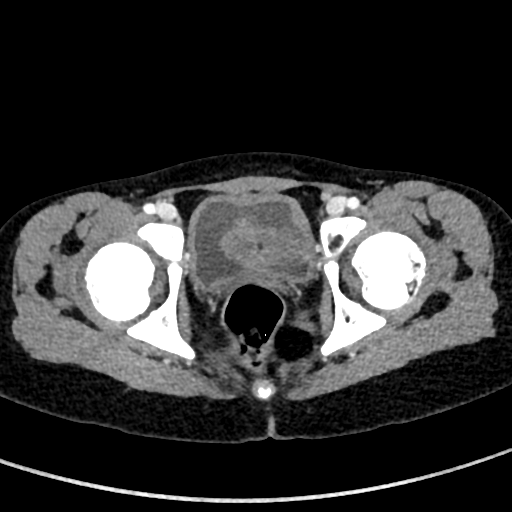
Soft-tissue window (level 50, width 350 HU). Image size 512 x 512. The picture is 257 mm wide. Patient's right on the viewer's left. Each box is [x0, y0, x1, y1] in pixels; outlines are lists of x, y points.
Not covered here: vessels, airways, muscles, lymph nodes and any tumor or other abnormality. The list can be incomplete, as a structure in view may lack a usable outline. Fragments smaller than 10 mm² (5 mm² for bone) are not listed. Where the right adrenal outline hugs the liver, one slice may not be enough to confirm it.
Axial CT, female, 9 years old, contrast given.
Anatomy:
Right femoral head at outline 120,242 132,244 144,251 154,270 147,291 149,298 147,307 129,319 111,319 99,312 90,297 85,278 86,267 91,258 102,247. Urinary bladder: outline 240,194 289,196 303,210 313,241 306,245 279,229 240,215 220,236 217,242 219,250 243,268 260,273 295,270 315,259 315,272 310,283 250,276 218,291 208,291 196,285 189,271 190,250 187,244 192,212 208,196. The small intestine is at outline 239,217 245,217 273,228 305,246 313,244 314,257 304,265 281,271 255,271 240,265 219,247 221,237; [248, 277, 292, 296]. Rectum at outline 245,281 259,282 272,288 281,296 285,304 284,316 270,341 267,362 259,373 247,369 234,355 222,322 222,308 228,293 235,285. The left femoral head is at outline 387,231 399,232 409,237 419,246 425,259 423,277 415,296 407,303 394,308 376,307 362,297 362,279 352,264 358,247 366,238. The other bones are at outline 148,223 169,224 182,231 182,253 177,262 182,272 175,313 179,335 193,351 194,356 191,359 132,337 127,332 128,328 159,308 170,292 167,269 172,261 158,254 147,240 137,234 138,230; [258, 387, 270, 397]; outline 348,216 354,216 363,220 366,223 364,227 352,237 340,251 338,250 344,241 343,236 338,233 334,235 329,233 327,235 327,248 332,255 327,257 324,252 320,234 322,223 335,217 342,218; outline 331,260 338,265 338,288 340,292 346,298 359,304 369,312 381,316 385,320 385,323 380,328 358,340 324,355 321,349 333,329 335,319 334,296 324,270 324,265. Skin surface at outline 249,151 296,153 353,166 442,178 474,188 509,211 510,388 444,413 358,435 258,441 241,445 192,445 142,439 103,427 59,419 1,399 1,222 24,206 57,192 143,174 206,156.